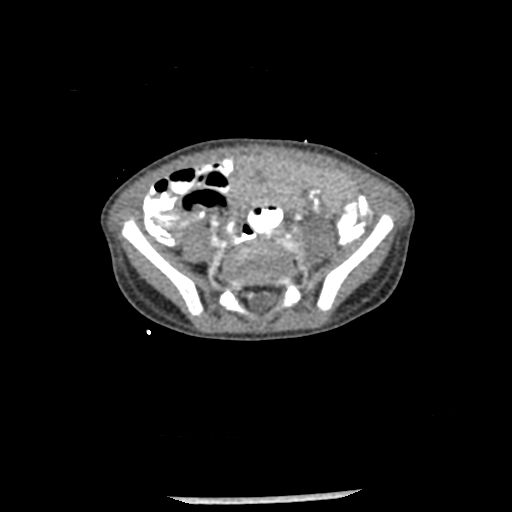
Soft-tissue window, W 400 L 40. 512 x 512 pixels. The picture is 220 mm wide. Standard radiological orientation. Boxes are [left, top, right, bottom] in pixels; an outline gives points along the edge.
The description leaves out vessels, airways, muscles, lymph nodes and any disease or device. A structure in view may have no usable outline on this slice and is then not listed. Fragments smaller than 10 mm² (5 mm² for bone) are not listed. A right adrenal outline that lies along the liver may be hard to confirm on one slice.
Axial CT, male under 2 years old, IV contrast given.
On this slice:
- Large intestine: [142, 177, 188, 249]; [226, 202, 284, 246]; [303, 186, 323, 217]; [334, 193, 372, 247]
- Small intestine: outline 244,153 274,153 340,170 355,180 359,191 348,197 331,219 324,215 323,188 317,184 307,186 301,195 309,215 288,216 278,201 262,200 250,205 239,221 236,217 224,219 215,216 201,223 183,217 178,197 170,189 169,172
- Bones: outline 130,220 134,222 148,243 161,257 173,268 193,282 199,303 202,308 198,314 193,314 189,310 186,301 175,284 123,235 122,231 124,224; [220, 291, 243, 311]; [284, 285, 299, 306]; outline 383,215 387,215 391,219 391,228 377,245 346,275 340,284 330,307 327,309 322,309 318,305 318,301 327,275 348,259 362,245 372,233
- Skin surface: outline 224,138 277,138 321,144 355,158 401,187 413,208 413,225 401,276 389,296 370,311 332,329 301,337 261,341 198,337 175,331 143,315 126,298 114,274 102,227 104,208 129,178 147,166 193,144